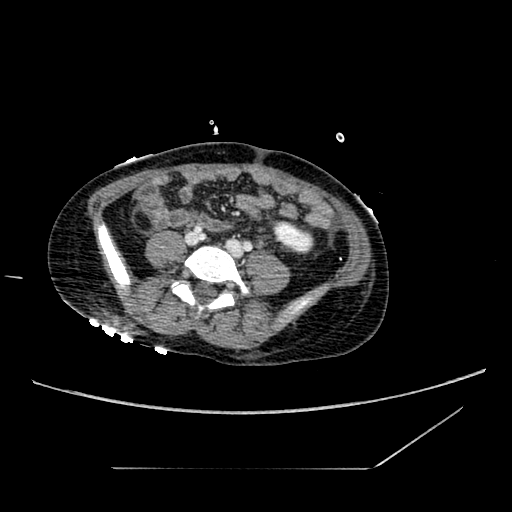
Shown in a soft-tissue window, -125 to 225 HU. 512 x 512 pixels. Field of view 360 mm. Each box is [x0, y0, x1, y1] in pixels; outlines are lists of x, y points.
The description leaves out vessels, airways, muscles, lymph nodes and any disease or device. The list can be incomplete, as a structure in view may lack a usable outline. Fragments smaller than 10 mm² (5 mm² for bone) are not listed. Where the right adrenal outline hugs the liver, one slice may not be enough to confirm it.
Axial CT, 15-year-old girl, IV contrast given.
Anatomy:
The small bowel is at outline 165,174 169,175 171,180 167,183 160,184 158,187 164,204 170,212 178,208 196,210 212,218 233,222 233,228 221,232 213,232 197,223 185,223 175,227 168,226 158,231 154,230 136,198 136,192 138,188 148,180; outline 228,166 257,168 274,177 315,190 334,210 331,226 325,229 306,222 303,218 311,207 298,202 299,194 295,192 282,195 271,185 264,188 273,196 277,206 262,207 260,209 262,218 251,220 238,210 234,203 236,194 258,195 258,188 261,186 247,170 243,171 234,181 218,177 215,181 198,182 193,187 191,199 186,203 180,201 178,191 187,183 180,169 187,167 210,169; [278, 200, 298, 219]. Left kidney: [273, 221, 313, 253]. Bone at outline 103,225 128,275 129,282 126,284 120,284 115,278 109,266 103,248 101,246 98,229; outline 175,282 177,282 179,285 185,284 189,288 194,298 193,304 190,304 183,300 172,291 172,285; outline 208,246 218,248 231,257 240,279 247,290 246,292 243,292 240,285 233,280 226,279 223,281 208,281 202,279 185,264 185,261 194,252 200,248; outline 225,293 231,294 234,301 232,305 222,306 214,309 208,307 214,300. Body surface (skin): outline 210,141 249,144 302,158 329,173 370,209 385,247 389,289 381,323 366,342 352,351 326,359 279,365 230,365 197,355 161,352 126,341 93,324 62,299 48,267 48,242 54,223 70,198 87,182 122,162.